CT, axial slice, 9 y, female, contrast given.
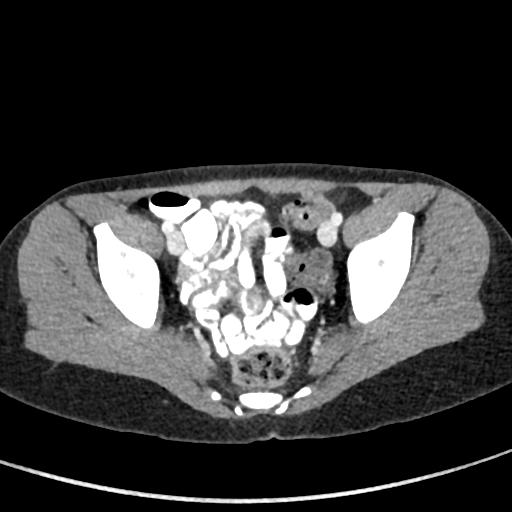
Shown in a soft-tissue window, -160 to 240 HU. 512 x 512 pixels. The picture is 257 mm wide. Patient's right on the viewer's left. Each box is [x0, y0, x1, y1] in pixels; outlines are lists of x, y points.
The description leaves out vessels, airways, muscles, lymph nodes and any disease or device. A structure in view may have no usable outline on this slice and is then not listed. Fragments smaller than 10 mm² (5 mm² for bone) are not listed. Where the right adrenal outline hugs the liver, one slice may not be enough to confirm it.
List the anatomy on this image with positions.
Small intestine at outline 164,190 190,196 205,206 228,198 259,202 270,221 290,233 294,251 285,256 282,265 287,286 306,286 318,296 317,311 297,344 290,348 262,345 223,358 220,356 209,330 182,303 176,291 175,271 186,241 172,220 150,210 148,200 154,192. Large intestine: outline 323,193 335,196 341,201 341,205 330,213 314,229 303,233 293,232 284,227 278,221 278,212 286,203 302,195; outline 316,246 325,248 331,253 332,265 337,271 335,290 333,294 327,298 323,298 307,285 297,284 289,286 284,271 284,263 289,254 306,252. Rectum at outline 261,347 280,348 289,353 292,368 288,379 283,384 274,388 253,388 233,382 232,365 235,360 241,354. Bones: outline 104,222 120,241 147,254 157,267 158,305 155,319 148,328 128,319 110,299 102,284 94,228; [212, 394, 218, 399]; [236, 408, 240, 413]; outline 257,392 278,394 281,396 281,399 280,401 268,408 253,408 242,403 240,400 240,396 242,394; [276, 401, 287, 413]; [294, 387, 310, 397]; outline 400,212 413,216 408,272 389,307 365,323 355,316 353,310 348,257 356,245 383,233. Skin surface at outline 267,162 314,162 421,172 459,188 510,229 510,386 427,417 356,435 264,441 242,447 182,444 103,429 46,413 1,395 0,241 1,236 19,220 56,192 87,180 205,164.